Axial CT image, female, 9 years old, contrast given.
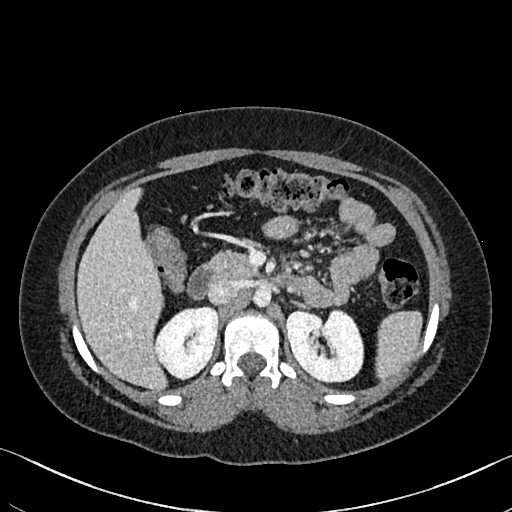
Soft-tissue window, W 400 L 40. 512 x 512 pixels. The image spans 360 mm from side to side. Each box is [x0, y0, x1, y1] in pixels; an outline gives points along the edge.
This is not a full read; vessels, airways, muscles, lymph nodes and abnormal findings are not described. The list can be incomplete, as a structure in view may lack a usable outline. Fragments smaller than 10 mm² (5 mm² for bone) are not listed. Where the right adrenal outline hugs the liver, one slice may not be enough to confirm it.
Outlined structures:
Spinal canal: [238, 353, 265, 374]. Liver: outline 135,188 144,190 133,210 139,218 140,236 153,262 163,295 152,338 155,358 167,380 167,386 162,389 142,387 108,369 86,339 77,306 77,277 84,252 108,214 125,194; about 58.2 cm² on this slice. Spleen at outline 402,311 418,311 421,314 422,326 419,341 411,361 402,371 391,378 379,380 375,373 374,363 378,350 378,327 387,316; about 12.4 cm² on this slice. Pancreas at [198, 252, 257, 280]; about 5.5 cm² on this slice. Duodenum at [187, 267, 215, 299]; outline 281,273 288,273 297,278 297,290 295,290 291,284 281,287 262,278 262,276 265,275 276,275; about 5.1 cm² on this slice. Small intestine: [261, 216, 298, 239]; outline 347,196 370,206 379,222 392,224 396,231 395,237 391,243 376,249 380,255 379,261 367,276 350,286 350,297 345,303 331,307 315,307 300,295 300,278 311,276 321,287 331,290 332,261 367,240 363,233 341,220 340,203; about 24.1 cm² on this slice. Large intestine at [146, 225, 187, 293]; outline 264,168 339,177 347,181 350,191 345,197 323,203 314,211 289,208 285,213 250,203 241,195 225,196 221,192 219,184 225,173 235,178 242,169 259,171; [378, 257, 419, 310]; about 37.8 cm² on this slice. Left adrenal gland at [289, 299, 311, 309]. Right kidney at outline 202,307 210,307 217,313 217,331 213,351 208,361 196,374 183,379 172,374 160,362 155,350 156,340 164,326 175,315 187,308; about 16.7 cm² on this slice. Left kidney: outline 334,310 346,313 357,326 363,343 364,356 361,367 354,377 346,381 327,382 311,376 296,359 287,337 286,321 293,312 297,311 317,316 321,320 321,326 311,330 308,339 318,357 331,359 336,354 336,348 323,333 323,328; about 19.1 cm² on this slice. Skeleton at outline 74,327 77,328 81,335 95,364 96,370 93,369 87,363 78,350 74,340; [159, 395, 181, 405]; outline 245,316 259,316 266,319 277,330 277,370 280,376 276,387 272,387 272,380 269,376 260,375 267,361 254,349 254,344 251,342 248,350 240,355 236,362 236,365 243,373 242,375 235,375 231,379 231,383 226,385 222,381 225,369 217,375 211,373 215,364 226,363 225,332 228,324 237,318; [280, 363, 295, 378]; [325, 394, 353, 404]; outline 435,305 437,305 438,308 437,326 430,344 424,350 425,334 432,310. Outer skin contour: outline 235,106 309,110 372,128 418,158 446,187 467,218 481,247 489,277 491,326 487,346 477,371 459,396 437,416 413,431 365,451 313,463 233,465 205,457 172,457 79,425 49,400 34,378 22,346 18,300 28,248 50,203 89,162 125,135 170,116.